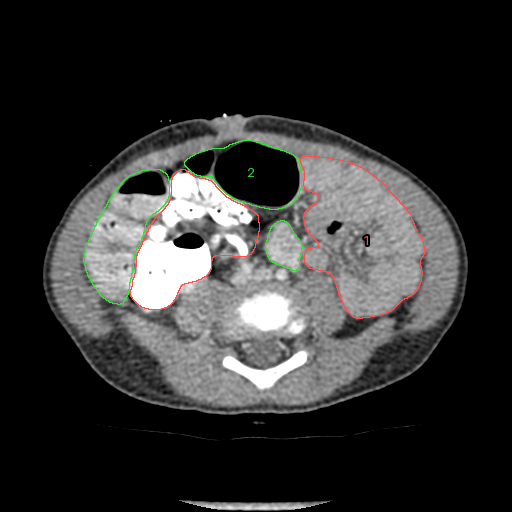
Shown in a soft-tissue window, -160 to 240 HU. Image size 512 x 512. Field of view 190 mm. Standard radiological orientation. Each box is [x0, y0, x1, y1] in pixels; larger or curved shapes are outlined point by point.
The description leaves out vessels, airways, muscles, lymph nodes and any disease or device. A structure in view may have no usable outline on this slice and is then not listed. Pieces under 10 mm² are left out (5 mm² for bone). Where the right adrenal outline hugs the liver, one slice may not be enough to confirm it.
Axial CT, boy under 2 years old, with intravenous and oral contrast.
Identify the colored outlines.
1: small intestine
2: large intestine
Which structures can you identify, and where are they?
[{"structure": "large intestine", "location": ["outline 148,169 160,169 167,174 169,196 146,222 135,251 126,299 120,304 112,303 99,294 87,275 83,261 85,247 100,214 120,183 129,175", "outline 241,140 266,144 289,152 298,159 301,188 292,203 282,208 269,209 239,201 226,194 211,176 196,175 184,165 184,161 195,153 223,148", "[265, 220, 302, 270]"]},
{"structure": "small intestine", "location": ["outline 180,169 211,180 227,197 254,211 258,215 258,236 251,254 214,256 209,273 183,284 170,305 148,309 138,305 130,296 136,255 150,224 168,203 172,176", "outline 302,156 339,159 362,167 381,181 411,214 424,246 420,260 421,281 413,294 390,311 369,317 353,317 344,307 333,277 305,264 305,251 318,243 306,230 303,216 319,196 303,186"]},
{"structure": "bones", "location": ["outline 300,351 306,353 306,360 301,365 291,369 280,376 269,387 263,388 258,387 247,377 226,367 222,363 225,357 231,356 249,368 264,371 282,364", "[240, 295, 289, 330]"]},
{"structure": "skin surface", "location": ["outline 248,115 307,121 353,138 416,175 450,211 466,250 465,292 451,327 430,357 411,374 366,395 302,413 222,415 185,411 147,403 116,389 89,365 56,319 44,289 44,256 54,228 77,193 121,151 159,128 185,120"]}]